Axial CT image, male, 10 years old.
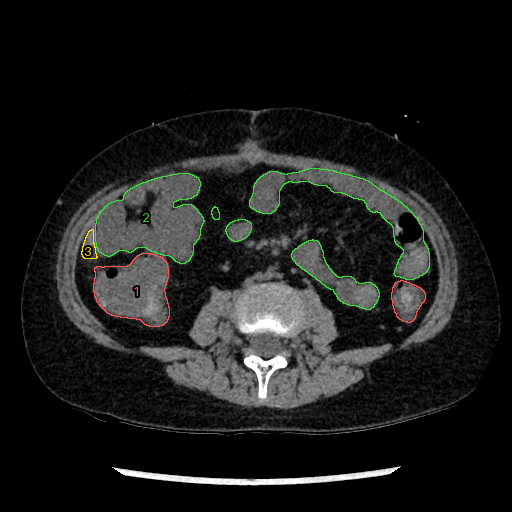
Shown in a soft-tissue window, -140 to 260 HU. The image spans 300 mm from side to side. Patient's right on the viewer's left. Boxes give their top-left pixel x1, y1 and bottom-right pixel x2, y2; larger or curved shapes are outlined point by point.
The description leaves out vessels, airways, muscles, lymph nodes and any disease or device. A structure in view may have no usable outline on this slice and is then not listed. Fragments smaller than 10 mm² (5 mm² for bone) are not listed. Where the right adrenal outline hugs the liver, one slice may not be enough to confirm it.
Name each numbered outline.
1: large intestine
2: small intestine
3: liver
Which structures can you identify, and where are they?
Liver: x1=81 y1=229 x2=97 y2=258. Small intestine at outline [177, 173, 192, 174, 200, 181, 196, 195, 173, 203, 174, 207, 193, 205, 204, 220, 190, 259, 179, 263, 168, 255, 145, 247, 131, 252, 119, 250, 110, 256, 99, 252, 95, 242, 95, 223, 104, 206, 121, 200, 127, 190, 142, 182]; x1=211 y1=206 x2=219 y2=219; x1=225 y1=219 x2=251 y2=241; outline [308, 168, 328, 169, 363, 178, 406, 206, 423, 229, 423, 240, 429, 252, 427, 271, 413, 279, 395, 276, 393, 273, 403, 250, 394, 241, 392, 226, 379, 212, 370, 211, 363, 200, 333, 192, 325, 185, 289, 181, 281, 187, 279, 204, 271, 213, 262, 213, 249, 206, 254, 183, 263, 174, 269, 171, 286, 174]; outline [312, 239, 319, 242, 326, 263, 337, 276, 351, 276, 359, 283, 371, 282, 377, 287, 379, 296, 373, 307, 365, 309, 343, 303, 337, 298, 332, 289, 326, 287, 295, 263, 291, 257, 292, 251, 302, 243]. Large intestine: outline [141, 253, 155, 254, 167, 263, 168, 277, 164, 291, 169, 316, 163, 325, 149, 326, 139, 319, 111, 315, 98, 304, 94, 296, 96, 266, 126, 266]; x1=391 y1=280 x2=425 y2=322. The skeleton is at outline [268, 315, 276, 319, 286, 328, 286, 330, 283, 332, 277, 332, 269, 328, 257, 329, 254, 331, 244, 331, 242, 329, 242, 327, 245, 324, 253, 324, 259, 319]; outline [248, 356, 257, 356, 264, 361, 270, 360, 276, 356, 281, 356, 286, 361, 285, 366, 274, 370, 270, 375, 267, 381, 266, 392, 263, 397, 259, 395, 259, 382, 256, 373, 244, 362, 244, 360]. Outer skin contour at outline [279, 106, 329, 112, 381, 128, 424, 157, 450, 186, 481, 240, 493, 271, 499, 300, 497, 337, 473, 388, 455, 404, 428, 415, 361, 431, 318, 435, 184, 433, 151, 429, 82, 411, 56, 396, 40, 379, 28, 356, 20, 304, 34, 244, 71, 179, 103, 149, 156, 122, 204, 110].